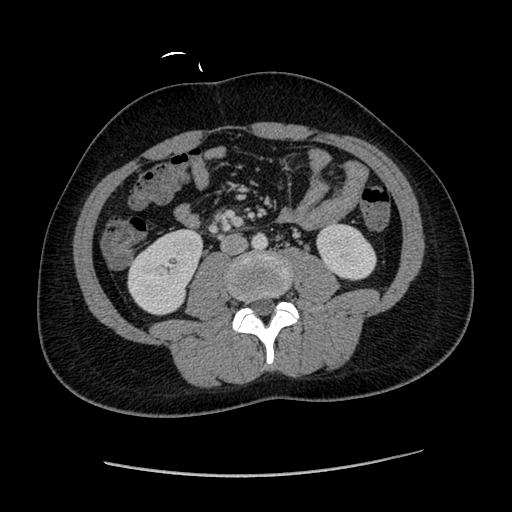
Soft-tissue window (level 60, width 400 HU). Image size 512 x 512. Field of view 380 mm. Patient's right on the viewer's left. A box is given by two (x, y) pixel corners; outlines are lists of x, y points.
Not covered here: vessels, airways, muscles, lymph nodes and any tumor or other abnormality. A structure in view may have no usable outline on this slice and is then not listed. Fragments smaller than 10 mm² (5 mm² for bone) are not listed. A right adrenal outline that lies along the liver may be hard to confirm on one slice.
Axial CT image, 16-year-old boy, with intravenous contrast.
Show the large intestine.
Outline (127, 214) (140, 214) (146, 220) (148, 230) (145, 237) (133, 247) (130, 265) (120, 270) (113, 270) (107, 265) (104, 259) (100, 243) (108, 221) (114, 216); outline (366, 185) (382, 185) (388, 190) (390, 194) (388, 222) (386, 227) (381, 231) (375, 231) (368, 228) (364, 222) (364, 217) (359, 202) (362, 189); 17.3 cm².
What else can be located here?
- Right kidney: outline (184, 229) (195, 232) (202, 241) (199, 260) (186, 284) (185, 297) (180, 306) (169, 313) (151, 313) (132, 297) (127, 284) (128, 273) (140, 254) (156, 240); 24.5 cm²
- Small intestine: outline (221, 145) (225, 146) (227, 150) (225, 156) (204, 160) (209, 182) (203, 188) (200, 189) (196, 180) (191, 178) (179, 187) (165, 205) (152, 202) (142, 209) (135, 209) (129, 204) (128, 200) (137, 179) (151, 166) (194, 146) (205, 149); outline (183, 201) (187, 203) (192, 211) (199, 215) (199, 227) (192, 228) (182, 225) (173, 217) (172, 210) (175, 206); outline (311, 148) (317, 148) (328, 155) (330, 170) (325, 176) (325, 182) (330, 187) (337, 187) (344, 181) (346, 174) (341, 165) (348, 160) (362, 162) (369, 169) (367, 179) (352, 209) (340, 220) (316, 229) (296, 223) (280, 222) (277, 219) (281, 209) (294, 209) (310, 191) (312, 181) (308, 151); 39.8 cm²
- Left kidney: outline (333, 224) (345, 224) (352, 227) (371, 246) (375, 254) (375, 265) (364, 277) (360, 279) (343, 277) (331, 269) (320, 255) (317, 245) (318, 235) (323, 228); 13.4 cm²
- Bones: outline (281, 302) (292, 304) (297, 311) (298, 317) (296, 318) (296, 321) (292, 324) (285, 325) (277, 333) (272, 344) (273, 360) (268, 363) (265, 344) (253, 333) (239, 332) (234, 329) (233, 321) (235, 315) (240, 310) (249, 308) (263, 326) (268, 328) (276, 314) (276, 307)
- Skin surface: outline (255, 72) (299, 74) (339, 89) (404, 140) (437, 175) (461, 222) (473, 270) (473, 303) (462, 338) (439, 365) (420, 378) (389, 391) (354, 399) (269, 399) (185, 417) (127, 415) (81, 399) (69, 391) (48, 366) (40, 345) (36, 312) (44, 237) (64, 188) (100, 130) (137, 98) (175, 84) (215, 82)